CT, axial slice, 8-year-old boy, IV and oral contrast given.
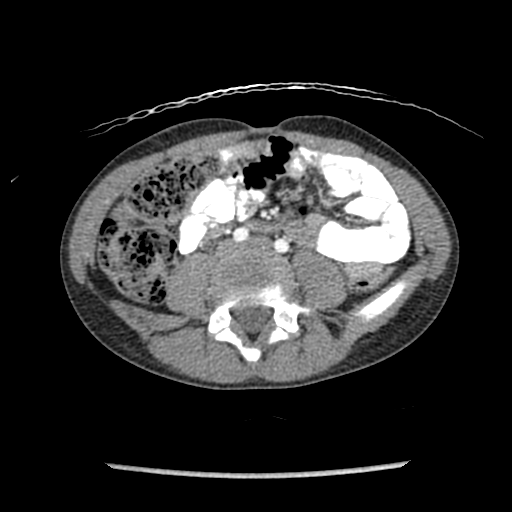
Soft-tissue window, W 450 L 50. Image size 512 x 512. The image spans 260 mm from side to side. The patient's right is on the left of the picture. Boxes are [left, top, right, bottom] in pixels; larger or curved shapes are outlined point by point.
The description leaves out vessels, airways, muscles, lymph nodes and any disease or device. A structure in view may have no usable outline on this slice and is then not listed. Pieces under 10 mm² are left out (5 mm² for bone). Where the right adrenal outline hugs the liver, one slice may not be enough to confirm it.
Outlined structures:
Small intestine: outline 260,134 281,134 305,148 350,155 377,166 395,190 410,223 411,239 402,256 396,261 341,259 294,240 286,232 290,221 308,214 336,213 325,187 315,178 278,183 250,219 212,225 192,252 181,254 177,244 182,226 195,199 218,176 220,150 229,143
Large intestine: outline 198,148 212,149 216,166 210,180 189,201 175,238 162,293 151,299 125,298 110,285 100,267 95,245 97,230 116,195 138,172 164,156; [287, 198, 323, 215]; [344, 262, 388, 292]
Skeleton: outline 229,301 234,301 235,303 227,308 230,316 230,323 228,327 241,341 241,346 243,348 255,348 259,351 259,357 255,361 248,360 235,344 226,340 216,339 215,335 211,333 208,329 210,323 209,320 212,314 220,306 223,306; outline 277,286 280,289 279,295 283,297 283,301 290,305 295,304 300,308 306,308 308,312 305,313 300,311 297,314 296,323 298,328 295,332 288,332 287,337 285,339 270,341 271,334 277,327 273,317 274,308 272,306 265,305 263,302 264,300 258,296 265,289 268,290; outline 397,284 402,284 404,286 394,301 384,310 380,313 367,318 365,314 360,312 365,306
Outer skin contour: outline 302,115 333,116 371,133 405,157 442,199 455,225 458,263 447,299 430,325 406,347 373,365 316,383 274,389 211,389 181,383 124,360 97,340 79,318 66,292 60,266 60,246 73,206 101,169 132,144 181,121 214,117 269,127